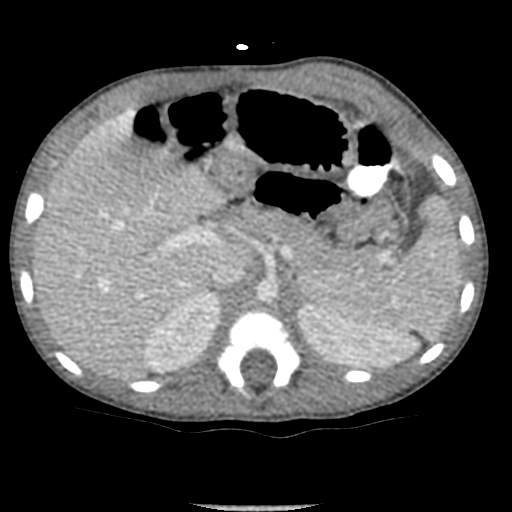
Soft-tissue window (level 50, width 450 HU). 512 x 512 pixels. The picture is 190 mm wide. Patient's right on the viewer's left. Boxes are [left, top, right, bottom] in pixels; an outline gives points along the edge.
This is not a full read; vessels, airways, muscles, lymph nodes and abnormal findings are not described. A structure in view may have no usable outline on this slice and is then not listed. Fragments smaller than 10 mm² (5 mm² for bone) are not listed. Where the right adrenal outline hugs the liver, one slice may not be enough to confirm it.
Axial CT image, male, younger than 2 years, IV and oral contrast given.
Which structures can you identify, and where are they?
| Structure | Location |
|---|---|
| Liver | outline 105,123 116,126 131,144 142,151 210,180 222,196 215,221 244,248 249,258 247,274 234,285 207,287 171,306 141,343 139,358 148,374 125,381 90,371 56,343 42,316 32,277 35,235 54,173 87,133 |
| Large intestine | outline 215,89 225,89 228,93 228,136 219,146 199,159 159,151 139,141 131,133 130,120 136,108; outline 264,170 332,178 346,189 350,202 343,209 317,222 259,205 252,197 252,188 256,177; [374, 218, 401, 244] |
| Right kidney | outline 206,292 214,292 218,295 220,311 216,328 204,350 198,357 179,369 164,373 151,371 142,358 143,347 150,333 177,305 |
| Duodenum | [210, 150, 256, 208] |
| Stomach | outline 246,86 300,92 340,108 347,116 352,133 350,165 339,174 322,175 264,165 240,151 232,143 231,113 236,93 |
| Spinal canal | [240, 350, 276, 384] |
| Pancreas | outline 266,211 298,218 328,241 346,248 382,246 387,252 387,262 376,272 342,271 313,264 297,264 292,257 292,249 287,243 260,237 248,229 247,220 253,215 |
| Left kidney | outline 306,303 410,333 419,340 420,346 407,359 384,368 353,368 330,363 314,353 300,331 297,313 |
| Spleen | outline 434,195 442,196 452,211 461,268 455,307 434,343 410,329 324,306 302,293 298,276 305,267 354,275 380,274 390,270 422,235 427,224 422,204 |
| Small intestine | outline 368,119 378,123 393,146 394,160 383,188 395,212 379,222 371,234 360,242 342,243 332,235 329,223 353,203 345,175 355,157 355,123 |
| Skeleton | [20, 272, 32, 301]; [25, 193, 43, 222]; [57, 353, 79, 373]; [132, 381, 157, 392]; outline 251,313 265,313 277,320 281,324 286,340 298,357 298,364 291,372 287,383 282,386 277,387 273,382 278,369 275,357 269,350 258,345 247,350 240,360 239,372 243,379 241,389 231,384 219,366 221,355 231,343 231,329 241,317; [347, 370, 369, 382]; [421, 343, 442, 362]; [432, 155, 456, 185]; [459, 215, 474, 243]; [461, 283, 473, 311] |
| Outer skin contour | outline 316,56 361,64 394,84 444,136 468,174 485,227 488,271 477,321 456,357 435,378 407,397 366,413 329,421 165,421 105,405 68,385 45,363 28,338 14,301 9,270 9,237 16,197 32,156 45,136 83,99 135,73 177,66 269,64 |